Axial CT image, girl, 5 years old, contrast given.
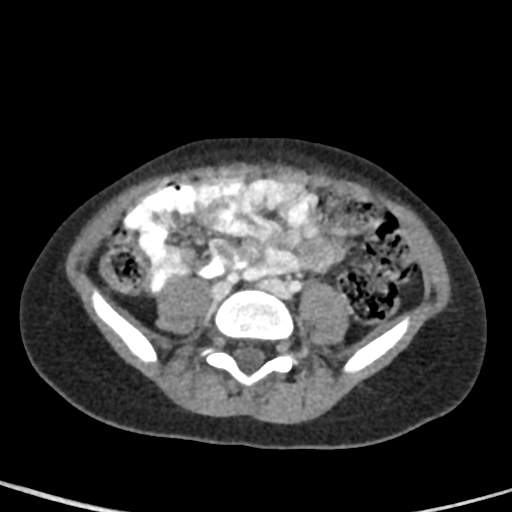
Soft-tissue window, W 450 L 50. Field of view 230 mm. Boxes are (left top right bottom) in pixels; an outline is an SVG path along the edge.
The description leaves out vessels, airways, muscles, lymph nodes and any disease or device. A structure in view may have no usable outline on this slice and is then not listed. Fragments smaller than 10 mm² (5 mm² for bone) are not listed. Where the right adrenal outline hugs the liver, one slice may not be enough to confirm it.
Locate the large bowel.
Outline M119 227L130 228L137 232V244L150 260L147 283L143 291L136 297L110 287L102 279L98 270V262L108 237L114 229Z; outline M325 190L383 204L396 214L405 229L419 269L400 287L397 311L382 323L368 325L356 321L338 290L336 270L347 257L349 246L343 236L325 235L320 228L319 202Z; area 22.8 cm².
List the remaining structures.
- Small bowel: outline M224 177H256L308 185L317 194L316 221L320 234L323 237L339 236L346 244V255L325 273L307 269L250 281L234 271L217 279H203L195 274L173 276L154 295H148L145 290L152 260L138 243L139 231L124 225L126 214L168 179Z; area 36.6 cm²
- Bone: outline M94 292H97L116 313L140 332L148 341L155 353L154 361H144L136 355L123 339L98 315L92 299Z; outline M206 350H211V353L221 352L228 355L233 359L238 369L247 377L251 376L259 370L267 362L280 356H290L294 360V362L286 372L272 370L263 377L248 385L239 381L226 369L216 367L210 364L207 361V357L211 353L208 352L203 354V352Z; outline M246 290H256L272 295L284 305L293 326L287 337L277 339L233 337L226 335L219 329L216 323V315L221 305L232 295Z; outline M405 319H407L408 322L406 330L390 348L361 369L356 371H347L345 369V366L348 361L358 350Z
- Body surface (skin): outline M218 136H282L342 148L387 170L445 222L475 272L487 322L486 347L480 371L459 404L405 434L372 445L345 449H266L143 435L113 427L71 405L42 379L22 341L20 299L26 278L54 231L90 196L133 168L181 144Z